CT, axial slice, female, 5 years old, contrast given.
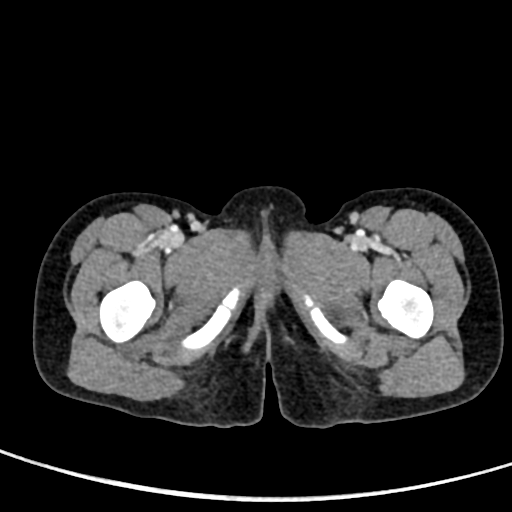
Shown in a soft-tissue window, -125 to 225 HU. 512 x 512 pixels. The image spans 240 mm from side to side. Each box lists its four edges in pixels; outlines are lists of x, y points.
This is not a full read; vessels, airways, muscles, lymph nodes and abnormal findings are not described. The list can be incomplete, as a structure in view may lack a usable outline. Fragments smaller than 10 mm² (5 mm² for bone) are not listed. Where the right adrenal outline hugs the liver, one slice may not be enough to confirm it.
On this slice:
[{"structure": "right proximal femur", "location": ["outline (136, 280) (142, 282) (147, 287) (155, 301) (155, 306) (144, 325) (133, 337) (124, 342) (115, 342) (105, 333) (101, 326) (99, 318) (100, 304) (108, 292) (129, 281)"]},
{"structure": "left proximal femur", "location": ["outline (393, 280) (401, 280) (416, 286) (429, 296) (432, 304) (433, 318) (428, 330) (423, 336) (418, 338) (410, 337) (392, 325) (380, 312) (378, 301) (384, 295) (388, 284)"]},
{"structure": "other bones", "location": ["outline (234, 289) (238, 291) (237, 299) (234, 306) (229, 310) (230, 315) (227, 321) (219, 332) (208, 343) (201, 347) (186, 347) (183, 344) (184, 340) (188, 336) (202, 328) (209, 321) (218, 307) (223, 304) (223, 300)", "outline (316, 307) (331, 326) (345, 338) (343, 342) (337, 343) (333, 341) (323, 334) (316, 325) (311, 314) (311, 311)"]},
{"structure": "skin surface", "location": ["outline (264, 185) (291, 191) (312, 215) (319, 218) (332, 214) (361, 194) (386, 188) (429, 190) (460, 207) (484, 236) (499, 280) (503, 347) (498, 367) (486, 387) (459, 406) (386, 423) (306, 428) (292, 423) (271, 408) (249, 425) (208, 428) (135, 417) (77, 401) (56, 392) (44, 381) (36, 366) (32, 344) (36, 281) (49, 244) (75, 211) (98, 197) (120, 192) (160, 194) (210, 210) (242, 190)"]}]